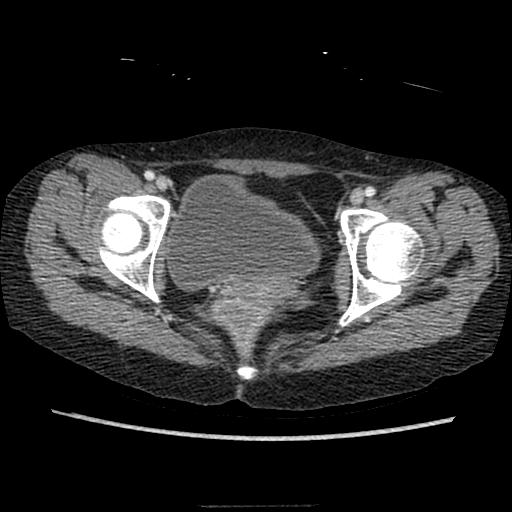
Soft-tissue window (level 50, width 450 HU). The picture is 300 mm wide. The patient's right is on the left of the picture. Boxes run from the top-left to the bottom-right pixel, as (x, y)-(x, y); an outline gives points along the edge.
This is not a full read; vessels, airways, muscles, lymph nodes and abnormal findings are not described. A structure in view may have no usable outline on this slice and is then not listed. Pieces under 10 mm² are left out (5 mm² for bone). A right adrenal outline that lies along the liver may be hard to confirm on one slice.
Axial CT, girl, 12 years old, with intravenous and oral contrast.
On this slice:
- Urinary bladder: outline (208, 175) (239, 177) (248, 192) (271, 201) (302, 222) (318, 247) (320, 259) (317, 267) (303, 276) (272, 284) (211, 283) (188, 291) (181, 289) (168, 268) (168, 235) (184, 194) (195, 181)
- Rectum: outline (220, 300) (232, 300) (256, 306) (263, 309) (267, 315) (268, 319) (257, 334) (254, 348) (249, 358) (243, 358) (238, 353) (229, 332) (214, 313) (214, 304)
- Right femoral head: (102, 213)-(140, 251)
- Left femoral head: outline (386, 224) (408, 226) (421, 241) (423, 247) (421, 262) (414, 274) (407, 279) (398, 281) (382, 279) (376, 276) (368, 266) (367, 244) (370, 234) (378, 227)
- Other bones: outline (136, 195) (156, 196) (164, 199) (169, 205) (165, 229) (153, 260) (152, 282) (158, 301) (154, 301) (113, 274) (99, 254) (99, 251) (103, 249) (118, 256) (129, 256) (145, 250) (148, 246) (150, 242) (149, 224) (135, 212) (114, 209) (109, 206) (110, 202) (117, 197); (238, 367)-(254, 378); outline (347, 209) (378, 211) (387, 218) (374, 224) (365, 232) (359, 231) (355, 254) (356, 265) (359, 273) (366, 280) (372, 278) (378, 281) (381, 279) (397, 282) (401, 285) (401, 290) (398, 295) (390, 300) (372, 307) (347, 324) (342, 325) (340, 320) (351, 303) (353, 292) (352, 265) (345, 241) (346, 237) (341, 226) (341, 215)
- Skin surface: outline (244, 126) (294, 130) (373, 152) (431, 160) (489, 185) (510, 211) (511, 240) (510, 299) (490, 353) (460, 373) (409, 393) (314, 411) (273, 411) (243, 403) (194, 405) (156, 397) (111, 381) (53, 353) (12, 324) (1, 299) (1, 211) (23, 176) (45, 160) (80, 146) (111, 142) (157, 143)